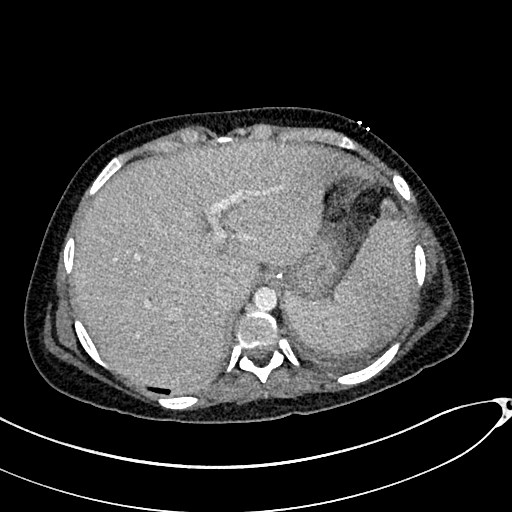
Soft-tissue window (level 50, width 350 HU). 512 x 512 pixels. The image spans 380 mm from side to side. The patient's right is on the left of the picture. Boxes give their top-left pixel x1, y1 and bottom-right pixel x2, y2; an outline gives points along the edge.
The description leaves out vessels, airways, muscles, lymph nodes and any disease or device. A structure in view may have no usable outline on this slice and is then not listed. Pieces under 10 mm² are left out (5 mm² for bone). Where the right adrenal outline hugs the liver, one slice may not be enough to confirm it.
CT, axial slice, 15 y, girl, with contrast.
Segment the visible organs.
Liver: outline [264, 139, 293, 140, 342, 150, 374, 167, 391, 186, 348, 175, 339, 177, 327, 188, 321, 224, 312, 246, 295, 264, 264, 264, 259, 268, 247, 299, 235, 313, 229, 327, 229, 351, 221, 372, 206, 387, 193, 392, 173, 390, 140, 383, 113, 370, 102, 359, 78, 319, 72, 295, 75, 233, 88, 204, 122, 167, 135, 160, 202, 142]
Spinal canal: x1=247 y1=345 x2=270 y2=362
Esophagus: x1=261 y1=267 x2=283 y2=287
Spleen: outline [385, 198, 392, 200, 404, 215, 413, 243, 411, 296, 403, 323, 388, 341, 366, 353, 348, 357, 315, 353, 292, 330, 284, 309, 283, 295, 290, 292, 311, 301, 327, 298, 352, 263]
Stomach: outline [325, 220, 337, 222, 343, 230, 349, 249, 347, 267, 333, 288, 321, 297, 311, 298, 286, 289, 283, 285, 284, 277, 315, 247]
Large intestine: x1=325 y1=177 x2=373 y2=218
Skeleton: x1=63 y1=239 x2=73 y2=272; outline [77, 321, 86, 331, 96, 349, 99, 358, 104, 365, 97, 362, 85, 350, 76, 332, 75, 324]; outline [114, 159, 116, 159, 119, 162, 119, 167, 96, 191, 90, 193, 93, 183, 102, 171]; x1=160 y1=396 x2=196 y2=409; x1=218 y1=138 x2=230 y2=141; outline [238, 336, 247, 344, 256, 341, 259, 343, 252, 347, 242, 346, 240, 348, 240, 352, 233, 366, 228, 370, 233, 349, 235, 346, 238, 346, 240, 344]; outline [275, 351, 281, 354, 283, 359, 279, 365, 269, 372, 264, 382, 252, 371, 245, 370, 240, 367, 240, 360, 245, 356, 256, 367, 263, 368, 270, 362]; x1=252 y1=311 x2=275 y2=328; outline [281, 339, 284, 339, 289, 345, 297, 361, 296, 365, 288, 358, 284, 350, 280, 347, 279, 341]; outline [395, 345, 397, 345, 397, 350, 393, 357, 372, 376, 363, 381, 352, 384, 341, 383, 338, 381, 338, 379, 342, 376, 357, 372, 371, 365, 391, 347]; outline [395, 176, 400, 177, 406, 183, 409, 190, 408, 199, 406, 199, 394, 185, 393, 179]; x1=415 y1=246 x2=425 y2=284
Outer skin contour: outline [271, 106, 323, 110, 354, 120, 391, 147, 414, 170, 447, 218, 469, 274, 473, 315, 463, 344, 444, 360, 384, 391, 326, 411, 290, 415, 271, 421, 155, 421, 101, 409, 54, 388, 40, 374, 28, 350, 24, 310, 46, 229, 81, 165, 106, 141, 145, 122, 183, 114]